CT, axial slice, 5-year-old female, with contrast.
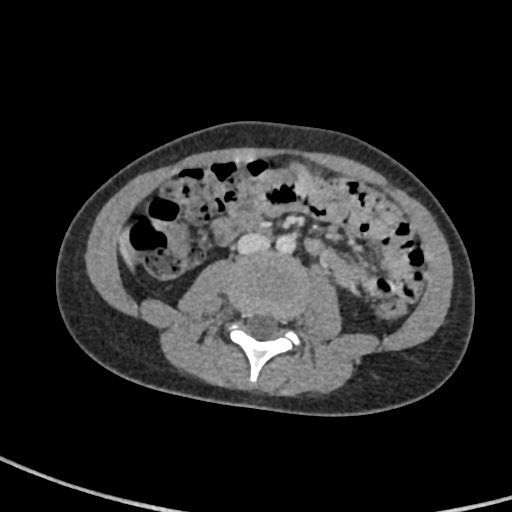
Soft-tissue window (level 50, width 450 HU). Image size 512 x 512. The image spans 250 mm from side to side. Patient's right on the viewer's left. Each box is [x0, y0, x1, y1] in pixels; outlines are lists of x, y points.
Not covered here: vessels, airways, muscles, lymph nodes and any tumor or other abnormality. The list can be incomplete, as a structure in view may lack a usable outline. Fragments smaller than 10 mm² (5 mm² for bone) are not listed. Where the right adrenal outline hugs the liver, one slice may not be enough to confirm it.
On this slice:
Liver: [119, 229, 133, 271]
Small intestine: outline 293,160 303,162 326,176 363,182 399,209 425,255 423,286 415,302 410,303 398,294 383,298 359,296 337,284 326,263 306,252 305,238 324,243 372,276 388,276 381,267 382,256 344,227 304,213 286,212 273,218 266,217 241,232 229,244 220,246 216,243 211,223 239,203 259,179; about 31.5 cm² on this slice
Large intestine: outline 262,157 273,159 274,164 250,185 242,199 207,222 191,224 191,235 205,248 205,256 199,264 177,277 162,280 134,260 127,233 130,221 145,210 160,187 181,168; [375, 297, 406, 319]; about 22.6 cm² on this slice
Skeleton: outline 235,329 242,331 259,342 272,341 281,337 284,338 288,332 292,332 296,335 298,343 296,344 292,342 289,349 271,356 260,368 255,381 252,381 250,379 250,361 244,349 230,337 230,333
Outer skin contour: outline 237,121 312,126 359,138 406,167 441,204 467,252 473,277 474,317 461,361 436,390 413,403 364,415 298,415 238,407 175,395 132,382 100,365 73,339 58,308 56,266 64,235 82,205 110,177 147,152 197,130